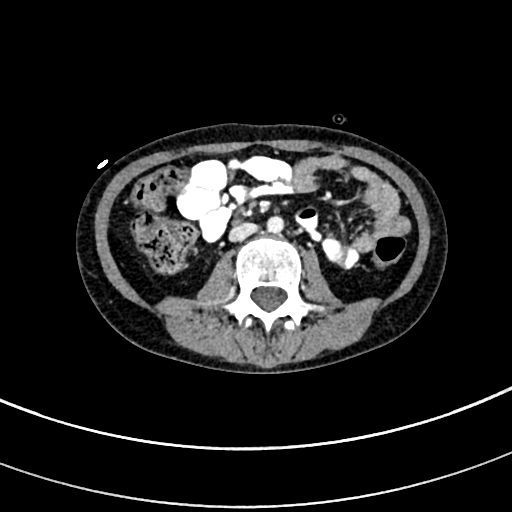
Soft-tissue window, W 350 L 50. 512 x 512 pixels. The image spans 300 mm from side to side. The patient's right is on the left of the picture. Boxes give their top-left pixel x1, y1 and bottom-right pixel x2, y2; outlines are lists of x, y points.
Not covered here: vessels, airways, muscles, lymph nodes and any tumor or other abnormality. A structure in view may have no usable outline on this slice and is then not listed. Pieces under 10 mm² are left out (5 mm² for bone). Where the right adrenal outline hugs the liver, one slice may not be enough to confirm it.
Axial CT, 10 y, female, with contrast.
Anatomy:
Large intestine: outline [164, 165, 179, 168, 186, 166, 189, 169, 189, 178, 177, 194, 166, 197, 163, 210, 152, 212, 163, 218, 188, 221, 199, 230, 199, 236, 188, 250, 182, 268, 171, 275, 160, 274, 151, 268, 146, 254, 136, 247, 129, 227, 132, 217, 138, 211, 129, 200, 135, 183]; x1=372 y1=235 x2=407 y2=270; about 19.9 cm² on this slice
Small intestine: outline [330, 154, 343, 155, 352, 164, 365, 166, 386, 181, 399, 196, 400, 214, 410, 221, 410, 231, 406, 234, 378, 235, 371, 250, 361, 253, 349, 269, 334, 264, 322, 245, 314, 241, 294, 217, 300, 208, 316, 207, 316, 229, 322, 234, 330, 231, 346, 244, 365, 229, 371, 232, 374, 229, 373, 212, 362, 200, 366, 185, 352, 177, 346, 168, 316, 171, 320, 176, 319, 188, 312, 192, 261, 195, 245, 201, 234, 209, 225, 230, 213, 242, 202, 237, 197, 220, 186, 219, 176, 206, 176, 197, 190, 180, 191, 167, 201, 160, 217, 159, 226, 163, 233, 157, 243, 161, 261, 155, 293, 165, 307, 156]; about 38.8 cm² on this slice
Skeleton: outline [262, 238, 286, 242, 294, 248, 299, 258, 300, 277, 297, 292, 301, 300, 312, 307, 300, 318, 298, 324, 293, 324, 292, 329, 285, 326, 286, 322, 293, 320, 290, 315, 277, 317, 267, 330, 259, 317, 249, 313, 240, 322, 226, 307, 237, 299, 241, 291, 236, 273, 239, 252, 250, 242] with a hole [259, 285, 279, 286, 288, 293, 288, 297, 277, 309, 265, 312, 249, 297, 250, 291]
Outer skin contour: outline [231, 122, 245, 125, 308, 124, 337, 129, 392, 150, 425, 177, 443, 211, 447, 228, 447, 257, 437, 290, 412, 327, 376, 349, 330, 365, 289, 373, 235, 373, 200, 367, 147, 351, 123, 337, 102, 316, 86, 290, 76, 257, 76, 226, 88, 191, 108, 166, 149, 142, 192, 128]